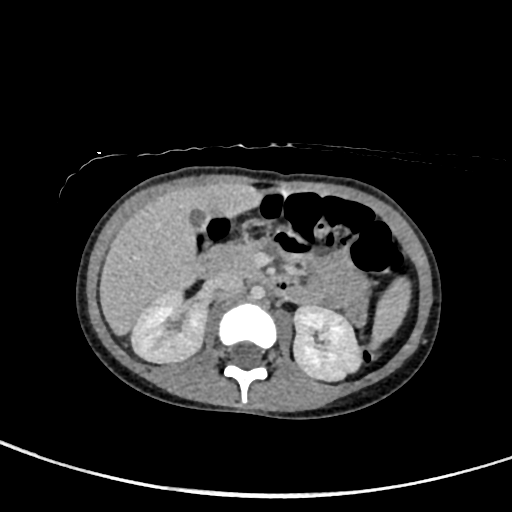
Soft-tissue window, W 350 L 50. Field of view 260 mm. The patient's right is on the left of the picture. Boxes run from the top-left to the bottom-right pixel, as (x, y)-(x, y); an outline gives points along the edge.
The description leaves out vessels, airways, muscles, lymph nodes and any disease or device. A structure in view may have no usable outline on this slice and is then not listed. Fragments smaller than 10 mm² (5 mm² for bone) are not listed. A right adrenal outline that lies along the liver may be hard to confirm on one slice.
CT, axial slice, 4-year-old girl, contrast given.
Structures:
| Label | Position |
|---|---|
| Liver | outline (234, 184) (253, 188) (259, 195) (259, 203) (235, 214) (214, 215) (203, 207) (191, 207) (186, 218) (194, 239) (193, 281) (187, 287) (159, 291) (138, 311) (129, 331) (117, 334) (104, 313) (100, 284) (108, 252) (123, 226) (146, 204) (170, 192) |
| Right kidney | outline (169, 289) (180, 291) (185, 305) (198, 303) (206, 308) (203, 339) (197, 351) (181, 361) (153, 363) (134, 351) (130, 335) (139, 313) (158, 294) |
| Gallbladder | (189, 208)-(206, 227) |
| Duodenum | outline (228, 241) (231, 241) (234, 244) (230, 246) (228, 249) (227, 265) (221, 271) (211, 277) (198, 277) (196, 275) (198, 258) (201, 255) (205, 254) (212, 246) (217, 244) (223, 244); (264, 276)-(296, 296) |
| Large intestine | (196, 217)-(233, 253); (236, 215)-(245, 223); outline (307, 191) (341, 196) (371, 207) (387, 224) (401, 248) (403, 258) (399, 270) (388, 274) (363, 272) (352, 262) (347, 246) (331, 248) (305, 240) (281, 222) (265, 220) (260, 214) (261, 197) (266, 192) (289, 194); (361, 345)-(375, 365) |
| Pancreas | (226, 244)-(263, 285) |
| Spinal canal | (230, 343)-(260, 369) |
| Small intestine | outline (279, 226) (305, 242) (330, 250) (347, 249) (352, 265) (368, 276) (372, 286) (367, 319) (362, 327) (357, 327) (345, 315) (327, 306) (316, 303) (299, 304) (290, 299) (298, 289) (293, 277) (307, 274) (305, 261) (300, 258) (287, 264) (257, 243) (258, 239) |
| Left kidney | outline (305, 305) (332, 310) (343, 316) (351, 325) (359, 347) (360, 363) (356, 370) (340, 380) (327, 381) (312, 377) (295, 361) (294, 315) (298, 308) |
| Spleen | outline (401, 276) (405, 276) (409, 280) (410, 284) (410, 294) (406, 311) (396, 330) (381, 344) (372, 349) (370, 345) (378, 304) (390, 285) |
| Bones | (220, 304)-(275, 348); outline (229, 365) (233, 365) (244, 371) (249, 371) (261, 367) (264, 368) (266, 371) (267, 374) (263, 379) (256, 378) (249, 383) (247, 387) (245, 402) (242, 400) (239, 382) (234, 377) (227, 376) (224, 374) (224, 370) |
| Skin surface | outline (193, 165) (233, 165) (283, 173) (346, 177) (377, 188) (398, 204) (427, 240) (437, 264) (441, 286) (435, 339) (427, 357) (411, 378) (383, 399) (355, 411) (314, 419) (283, 419) (166, 403) (134, 389) (112, 373) (91, 348) (78, 318) (76, 279) (82, 252) (97, 222) (128, 190) (157, 174) |